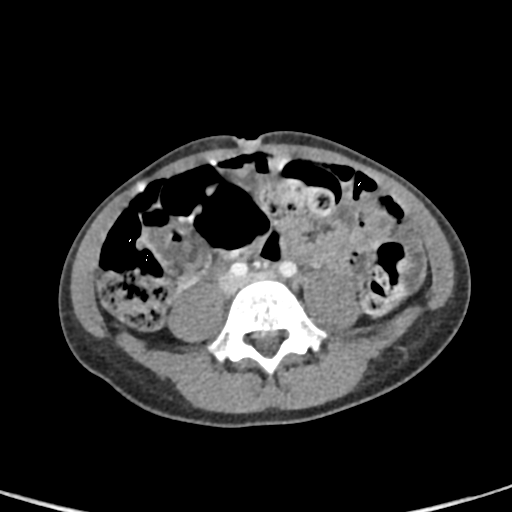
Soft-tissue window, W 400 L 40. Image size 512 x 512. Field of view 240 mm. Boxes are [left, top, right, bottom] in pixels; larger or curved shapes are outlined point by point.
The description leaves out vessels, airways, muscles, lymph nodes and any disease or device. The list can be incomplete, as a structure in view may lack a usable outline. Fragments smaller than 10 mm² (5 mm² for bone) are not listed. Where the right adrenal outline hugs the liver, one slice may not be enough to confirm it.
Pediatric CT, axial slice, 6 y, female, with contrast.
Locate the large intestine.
Outline 126,207 138,212 145,241 174,272 179,285 162,328 154,332 140,332 124,325 105,310 96,294 95,269 100,246 114,218; outline 289,157 308,158 324,166 341,182 344,197 339,206 328,215 299,215 291,218 283,232 284,261 268,263 256,256 256,250 273,223 254,193 276,166; outline 389,238 402,241 409,250 410,263 405,284 406,293 399,305 393,310 373,319 368,317 360,308 359,297 366,285 367,269 375,246 381,240; about 33.1 cm² on this slice.
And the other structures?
- Small intestine: outline 249,150 266,150 281,156 252,192 269,218 269,229 249,258 230,264 214,280 199,280 182,289 176,271 146,239 140,212 126,204 140,187 153,178; outline 322,161 361,169 405,209 426,257 425,279 416,293 410,296 407,293 412,252 400,237 382,237 374,243 367,258 364,283 359,290 349,277 338,271 304,268 288,260 285,230 289,222 297,217 329,217 345,200 344,183; about 47.9 cm² on this slice
- Skeleton: outline 265,281 282,284 294,296 312,324 325,334 317,336 317,349 310,345 302,354 288,352 271,372 253,358 243,357 233,361 225,356 220,360 208,349 222,332 238,293 246,286 with a hole 278,328 287,329 289,337 271,359 264,358 241,339 249,331
- Outer skin contour: outline 277,131 304,132 340,144 396,173 436,206 459,238 467,258 470,292 463,320 442,352 410,380 375,399 319,419 283,425 212,427 150,413 89,371 70,349 62,330 58,304 60,277 68,252 85,222 113,192 169,152 209,136 252,138